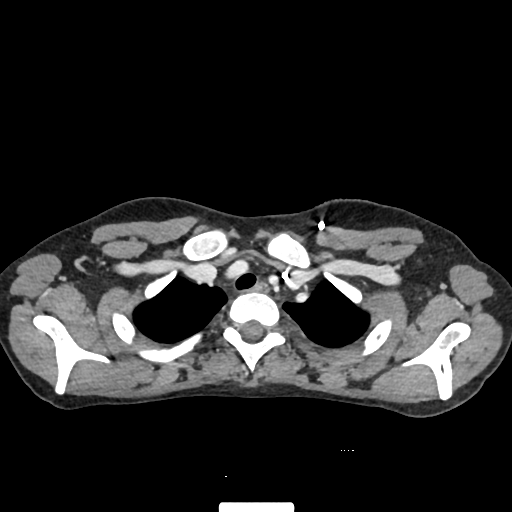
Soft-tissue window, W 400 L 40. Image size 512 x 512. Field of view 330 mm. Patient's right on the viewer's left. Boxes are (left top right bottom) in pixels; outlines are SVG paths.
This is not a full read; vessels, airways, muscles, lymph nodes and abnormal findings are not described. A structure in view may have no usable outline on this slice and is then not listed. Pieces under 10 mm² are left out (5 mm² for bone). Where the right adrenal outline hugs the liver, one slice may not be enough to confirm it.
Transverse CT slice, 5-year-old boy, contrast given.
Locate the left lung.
Outline M323 282H328L356 308L367 315V326L364 331L343 345L330 347L312 340L283 307L286 303L303 304Z; 13.5 cm².
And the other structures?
- Spinal canal: (241 321 263 340)
- Right lung: outline M176 278H183L210 288L217 287L222 290L227 299L211 319L195 333L173 342L156 341L137 327L134 322V311L140 304L159 294Z; 16.3 cm²
- Esophagus: (257 281 269 292)
- Bones: outline M38 315L51 316L55 318L63 325L71 338L80 348L102 355L108 361L104 362L85 358L77 360L70 370L63 392H57L56 384L58 366L55 345L52 338L47 333L36 327L33 323V319Z; (113 314 134 343); outline M196 335H199V338L188 351L167 362L154 361L145 358L140 353L145 350H169Z; outline M174 270V277L166 285L154 295L150 297L146 296L145 290L151 283L163 278Z; (183 231 226 260); outline M228 327L233 328L240 335L241 339L248 344L259 343L269 333L274 332L282 336L284 341L281 344L271 347L262 354L255 363L254 368L252 370L236 347L224 337V332Z; (230 293 278 326); (268 234 309 268); outline M326 271L334 277L342 280L358 290L361 294V299L358 302H355L348 297L324 275V272Z; outline M386 320H389L391 322L390 331L386 339L377 349L371 353L364 354V350L366 348L365 341L367 337L378 324Z; outline M457 322L466 324L469 327L470 332L464 340L451 349L449 354L452 371L451 394L446 399H442L439 395L435 375L429 366L425 364H412L405 366L403 364L425 351L450 324Z
- Skin surface: outline M145 197L176 198L242 216L297 212L338 198L368 200L416 214L453 233L479 259L510 281V351L467 401L450 411L427 417L310 397H178L72 409L52 405L32 391L1 350V269L53 234L118 204Z